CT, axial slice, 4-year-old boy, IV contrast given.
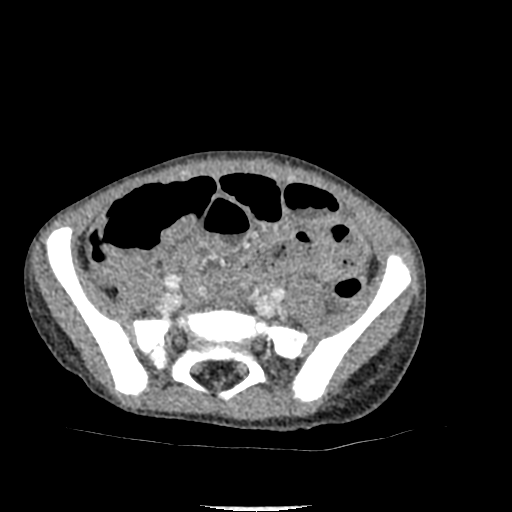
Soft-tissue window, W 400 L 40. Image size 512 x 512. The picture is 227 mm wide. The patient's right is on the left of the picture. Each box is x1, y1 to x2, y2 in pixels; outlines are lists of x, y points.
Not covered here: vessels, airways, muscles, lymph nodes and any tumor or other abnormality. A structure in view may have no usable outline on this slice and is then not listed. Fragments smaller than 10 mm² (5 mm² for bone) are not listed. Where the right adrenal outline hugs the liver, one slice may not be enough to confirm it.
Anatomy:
Large bowel: outline [196, 172, 212, 173, 218, 185, 217, 194, 196, 226, 173, 243, 152, 268, 134, 272, 109, 286, 96, 281, 88, 269, 85, 239, 104, 208, 126, 190, 147, 180]; outline [335, 220, 355, 226, 370, 250, 365, 267, 365, 286, 356, 299, 345, 301, 336, 298, 324, 281, 308, 271, 267, 280, 249, 279, 236, 272, 236, 265, 242, 257, 260, 242, 285, 236, 298, 228, 317, 231]
Small bowel: outline [227, 171, 259, 172, 280, 180, 317, 184, 338, 197, 351, 219, 333, 219, 316, 229, 298, 226, 287, 233, 257, 241, 233, 266, 238, 277, 251, 283, 249, 291, 233, 299, 198, 303, 184, 293, 183, 274, 180, 271, 165, 272, 158, 263, 173, 245, 186, 238, 203, 220, 219, 195, 218, 175]
Bone: outline [62, 227, 71, 230, 71, 261, 82, 291, 102, 315, 119, 324, 146, 373, 145, 387, 135, 395, 116, 389, 99, 344, 52, 269, 47, 240, 55, 230]; x1=133 y1=316 x2=169 y2=367; outline [216, 346, 224, 346, 234, 353, 239, 352, 243, 355, 249, 356, 263, 371, 264, 381, 254, 383, 227, 399, 221, 396, 220, 394, 222, 392, 232, 389, 243, 381, 250, 372, 244, 362, 233, 357, 222, 359, 202, 359, 191, 366, 189, 369, 190, 377, 204, 390, 197, 390, 174, 379, 172, 375, 173, 366, 188, 350, 201, 352, 210, 347, 214, 348]; outline [220, 310, 251, 316, 257, 323, 261, 322, 267, 327, 287, 327, 304, 333, 307, 337, 299, 354, 291, 358, 281, 355, 275, 350, 274, 342, 271, 338, 268, 339, 267, 333, 257, 332, 240, 341, 226, 340, 217, 342, 200, 337, 187, 323, 188, 316, 191, 314]; outline [391, 255, 398, 256, 408, 269, 409, 283, 347, 349, 323, 393, 310, 401, 295, 397, 294, 381, 308, 357, 321, 340, 344, 330, 366, 311, 380, 287, 387, 260]
Body surface (skin): outline [211, 151, 272, 152, 312, 164, 380, 205, 415, 242, 425, 275, 421, 334, 401, 380, 392, 393, 369, 413, 343, 423, 296, 431, 239, 429, 138, 415, 97, 395, 65, 368, 42, 340, 30, 315, 24, 287, 26, 257, 40, 229, 61, 210, 98, 190, 170, 160]